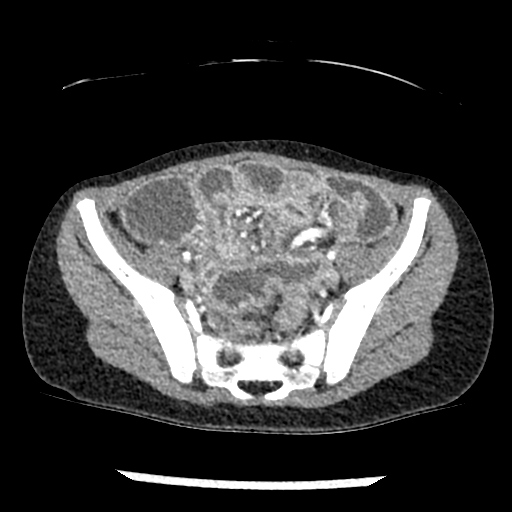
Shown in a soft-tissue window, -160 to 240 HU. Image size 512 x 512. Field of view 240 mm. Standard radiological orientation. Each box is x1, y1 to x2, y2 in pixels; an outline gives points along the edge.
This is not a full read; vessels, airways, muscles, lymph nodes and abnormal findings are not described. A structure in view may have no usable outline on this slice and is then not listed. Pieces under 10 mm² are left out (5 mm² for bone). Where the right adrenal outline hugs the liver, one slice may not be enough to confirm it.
Transverse CT slice, girl, 5 years old, contrast-enhanced.
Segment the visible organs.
Small intestine: outline [241, 160, 271, 162, 304, 170, 314, 176, 345, 174, 361, 178, 376, 186, 389, 199, 396, 211, 396, 224, 369, 243, 323, 239, 317, 245, 323, 254, 323, 265, 313, 287, 301, 285, 285, 289, 272, 302, 244, 313, 219, 313, 206, 299, 197, 250, 189, 243, 159, 246, 137, 240, 122, 223, 120, 204, 129, 191, 152, 178, 195, 174, 213, 164, 231, 164]
Large intestine: x1=224 y1=319 x2=260 y2=335; x1=271 y1=287 x2=308 y2=330
Skeleton: outline [420, 197, 430, 203, 418, 250, 380, 300, 345, 375, 334, 383, 328, 382, 322, 360, 316, 367, 319, 372, 310, 387, 293, 389, 285, 397, 275, 400, 265, 396, 283, 385, 280, 379, 239, 379, 237, 387, 250, 397, 237, 398, 226, 387, 206, 382, 196, 355, 196, 368, 191, 379, 183, 382, 176, 378, 141, 306, 95, 252, 76, 206, 85, 198, 93, 200, 100, 225, 122, 259, 140, 275, 171, 292, 196, 353, 196, 339, 200, 333, 189, 320, 185, 307, 188, 300, 198, 315, 201, 332, 222, 340, 222, 346, 215, 353, 216, 364, 220, 368, 233, 368, 244, 359, 237, 346, 271, 344, 286, 348, 276, 358, 280, 364, 299, 371, 305, 356, 298, 348, 292, 348, 293, 342, 322, 330, 325, 344, 328, 344, 329, 330, 346, 302, 345, 294, 371, 279, 394, 256, 409, 228, 413, 202]; x1=322 y1=304 x2=332 y2=321
Outer skin contour: outline [257, 139, 313, 144, 378, 166, 421, 176, 443, 188, 459, 205, 477, 236, 487, 265, 493, 300, 493, 326, 489, 350, 479, 374, 456, 399, 433, 411, 352, 431, 323, 434, 229, 432, 183, 427, 87, 405, 53, 387, 37, 373, 28, 357, 23, 336, 24, 283, 38, 234, 61, 196, 84, 180, 123, 170, 172, 150, 207, 142]